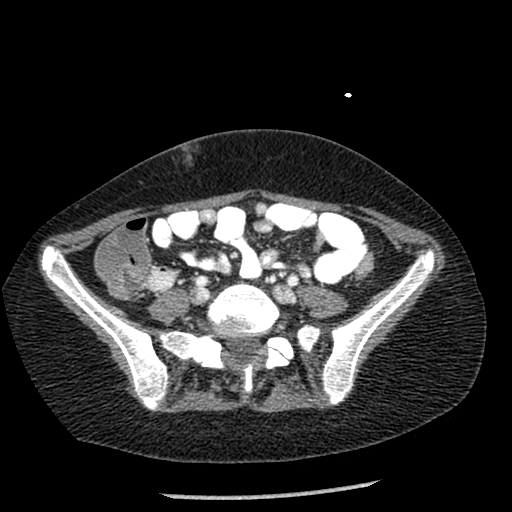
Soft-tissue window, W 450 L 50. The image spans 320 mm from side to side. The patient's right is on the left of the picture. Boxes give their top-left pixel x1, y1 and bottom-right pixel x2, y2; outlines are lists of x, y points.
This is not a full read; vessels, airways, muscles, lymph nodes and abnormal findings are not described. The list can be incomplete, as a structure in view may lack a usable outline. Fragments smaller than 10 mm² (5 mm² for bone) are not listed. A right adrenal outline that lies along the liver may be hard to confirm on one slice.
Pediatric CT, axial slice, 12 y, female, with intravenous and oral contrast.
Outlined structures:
| Structure | Location |
|---|---|
| Large intestine | outline [138, 216, 147, 217, 144, 238, 151, 263, 138, 287, 139, 293, 131, 299, 123, 301, 112, 297, 107, 292, 105, 284, 95, 271, 94, 254, 98, 244, 119, 224]; outline [369, 250, 372, 252, 374, 257, 374, 269, 367, 273, 360, 281, 357, 281, 354, 277, 354, 271] |
| Small intestine | x1=140 y1=264 x2=179 y2=293; outline [258, 201, 269, 205, 285, 203, 316, 214, 333, 212, 349, 218, 365, 235, 367, 250, 353, 269, 336, 283, 306, 279, 288, 270, 270, 270, 259, 279, 250, 280, 238, 275, 242, 260, 240, 251, 215, 239, 209, 226, 201, 223, 188, 240, 174, 236, 165, 248, 153, 239, 152, 227, 158, 218, 193, 209, 235, 205, 247, 213, 243, 238, 259, 258, 266, 248, 282, 244, 280, 261, 302, 260, 312, 264, 318, 256, 336, 248, 325, 244, 319, 252, 314, 251, 315, 225, 293, 230, 274, 227, 265, 232, 256, 231, 251, 222]; outline [193, 246, 197, 246, 199, 253, 202, 255, 213, 253, 225, 253, 229, 260, 231, 276, 229, 277, 218, 271, 208, 271, 201, 269, 182, 261, 178, 257, 177, 253, 179, 251] |
| Bones | outline [48, 246, 61, 255, 78, 283, 103, 308, 150, 337, 153, 350, 165, 366, 167, 375, 162, 391, 164, 393, 156, 400, 154, 408, 148, 407, 135, 394, 130, 367, 114, 339, 59, 287, 42, 267, 42, 257]; x1=160 y1=332 x2=222 y2=367; outline [239, 284, 253, 286, 277, 308, 277, 317, 264, 331, 232, 333, 217, 324, 208, 315, 214, 300, 225, 289]; x1=244 y1=365 x2=251 y2=391; x1=266 y1=337 x2=293 y2=368; x1=298 y1=326 x2=319 y2=351; outline [429, 251, 433, 254, 431, 270, 370, 334, 358, 354, 351, 386, 339, 401, 332, 403, 330, 395, 324, 388, 323, 379, 325, 364, 334, 346, 332, 331, 353, 321, 386, 296, 407, 275, 419, 258] |
| Skin surface | outline [253, 128, 304, 132, 350, 148, 402, 181, 448, 224, 469, 259, 485, 307, 485, 347, 473, 385, 451, 410, 409, 433, 363, 449, 299, 461, 174, 463, 139, 457, 80, 439, 59, 418, 32, 379, 10, 326, 1, 296, 2, 284, 25, 245, 46, 222, 105, 182, 182, 142, 217, 132] |